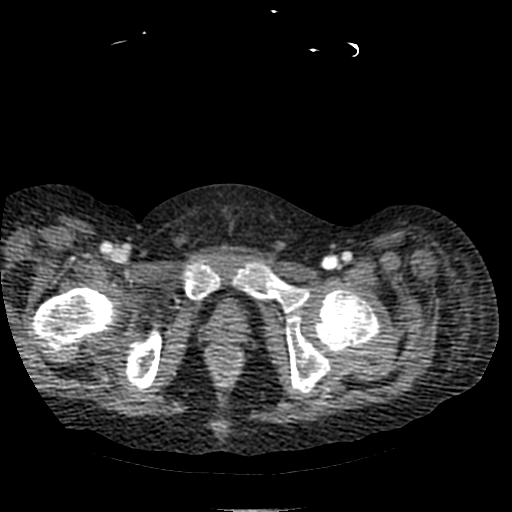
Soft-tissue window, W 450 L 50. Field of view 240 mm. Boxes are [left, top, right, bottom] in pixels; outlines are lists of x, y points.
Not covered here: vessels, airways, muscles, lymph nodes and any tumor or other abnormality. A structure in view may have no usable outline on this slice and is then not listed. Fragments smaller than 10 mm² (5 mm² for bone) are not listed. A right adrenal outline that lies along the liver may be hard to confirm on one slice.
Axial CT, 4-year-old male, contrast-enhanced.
On this slice:
Urinary bladder at [208, 296, 245, 340]. The rectum is at [205, 343, 243, 387]. The right proximal femur is at outline 75,288 90,288 102,294 113,308 112,319 100,331 88,333 69,343 53,347 34,331 34,317 43,303. The left proximal femur is at outline 337,290 350,291 360,296 371,308 378,329 367,341 353,344 343,350 332,350 326,347 320,339 317,329 321,307 325,298 331,292. Other bones: [126, 332, 161, 388]; [186, 265, 219, 299]; outline 248,264 264,266 285,284 306,291 308,294 307,298 300,305 289,312 286,312 284,306 274,297 258,298 240,289 233,282 238,271 244,269; outline 292,316 297,316 300,319 300,325 303,329 301,332 302,336 318,352 329,367 329,369 306,392 294,388 291,381 288,337 283,332 283,329 288,318. The outer skin contour is at outline 221,183 261,188 335,223 354,222 383,208 401,204 424,206 453,221 479,252 497,301 497,336 476,381 425,415 395,429 352,441 260,455 139,450 66,424 34,383 1,303 1,210 20,190 41,184 72,186 128,211 142,213 187,190.